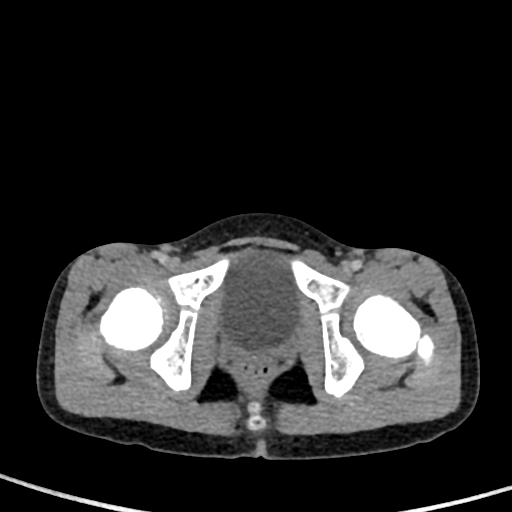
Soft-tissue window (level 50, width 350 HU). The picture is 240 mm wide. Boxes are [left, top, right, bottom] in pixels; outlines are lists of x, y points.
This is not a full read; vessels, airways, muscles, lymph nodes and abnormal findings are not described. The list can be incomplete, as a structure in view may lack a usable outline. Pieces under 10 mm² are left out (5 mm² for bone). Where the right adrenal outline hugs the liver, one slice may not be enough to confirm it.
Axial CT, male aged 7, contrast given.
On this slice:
Bladder: outline 246,250 278,252 290,259 301,300 302,318 293,338 274,352 250,354 239,351 224,340 218,326 217,303 230,258; area 16.1 cm²
Rectum: outline 239,356 269,356 275,361 275,368 260,393 252,394 245,388 232,364 234,359; area 2.6 cm²
Upper right femur: outline 131,288 139,288 148,292 158,302 162,311 162,326 158,335 145,347 134,350 109,344 100,331 102,316 113,299 120,292; area 6.6 cm²
Upper left femur: outline 373,295 383,295 395,300 417,322 419,334 421,336 426,334 432,340 433,352 429,364 424,364 416,348 406,355 394,357 372,352 359,341 354,330 354,315 358,307; area 7.7 cm²
Remaining bones: outline 182,310 195,312 197,315 195,318 190,358 190,384 186,389 175,390 151,367 150,362 152,354 168,341 177,328; outline 221,260 227,261 227,267 222,280 213,291 203,297 199,307 194,309 188,304 180,304 177,301 168,280 174,276 209,267; [247, 402, 265, 429]; outline 295,261 341,282 348,288 341,303 326,313 338,315 339,334 353,346 363,362 363,369 351,387 339,397 325,389 323,314 318,303 300,289 292,266
Body surface (skin): outline 246,213 273,213 296,218 354,246 411,250 432,258 449,270 468,300 479,353 479,390 467,417 440,437 411,447 369,455 300,461 169,454 84,435 54,420 38,394 36,363 48,299 66,266 98,246 174,240 223,218